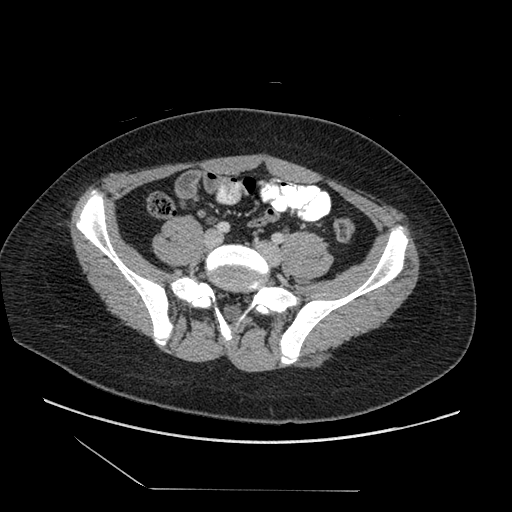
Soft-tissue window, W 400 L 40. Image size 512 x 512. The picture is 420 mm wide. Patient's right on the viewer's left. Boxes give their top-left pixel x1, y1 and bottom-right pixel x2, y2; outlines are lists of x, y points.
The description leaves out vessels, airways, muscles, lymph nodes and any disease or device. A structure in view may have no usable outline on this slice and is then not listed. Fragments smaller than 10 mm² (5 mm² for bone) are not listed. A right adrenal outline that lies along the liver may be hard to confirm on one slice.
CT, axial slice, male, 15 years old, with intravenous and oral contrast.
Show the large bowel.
At x1=146 y1=191 x2=178 y2=218; x1=334 y1=217 x2=355 y2=243.
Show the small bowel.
Outline [193, 169, 206, 169, 226, 177, 250, 175, 257, 180, 267, 181, 275, 178, 301, 186, 318, 186, 322, 192, 328, 194, 330, 211, 315, 221, 305, 221, 290, 217, 288, 209, 276, 222, 251, 228, 247, 225, 248, 221, 263, 214, 268, 206, 257, 194, 252, 197, 242, 195, 235, 204, 217, 203, 215, 195, 208, 194, 201, 182, 199, 190, 185, 209, 178, 202, 174, 183, 178, 176].
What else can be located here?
Bone: outline [94, 191, 101, 197, 103, 202, 106, 232, 116, 256, 129, 270, 157, 284, 164, 291, 167, 300, 166, 314, 171, 325, 168, 336, 162, 339, 165, 341, 164, 344, 156, 341, 152, 319, 139, 292, 115, 262, 87, 238, 76, 225, 84, 206]; x1=172 y1=278 x2=214 y2=307; x1=206 y1=245 x2=268 y2=273; outline [216, 308, 230, 330, 231, 338, 228, 340, 222, 334, 220, 323, 216, 314]; x1=251 y1=282 x2=257 y2=287; x1=251 y1=287 x2=296 y2=312; outline [400, 227, 407, 243, 399, 272, 384, 284, 331, 310, 308, 332, 295, 360, 291, 363, 284, 363, 281, 360, 283, 354, 280, 341, 300, 310, 314, 300, 338, 300, 363, 285, 376, 268, 390, 234]
Body surface (skin): outline [217, 108, 299, 114, 340, 124, 385, 148, 429, 187, 457, 231, 475, 291, 475, 324, 471, 340, 463, 356, 449, 371, 409, 397, 360, 417, 304, 425, 265, 425, 172, 411, 109, 393, 69, 374, 16, 340, 1, 290, 0, 248, 23, 214, 68, 168, 109, 140, 167, 116]